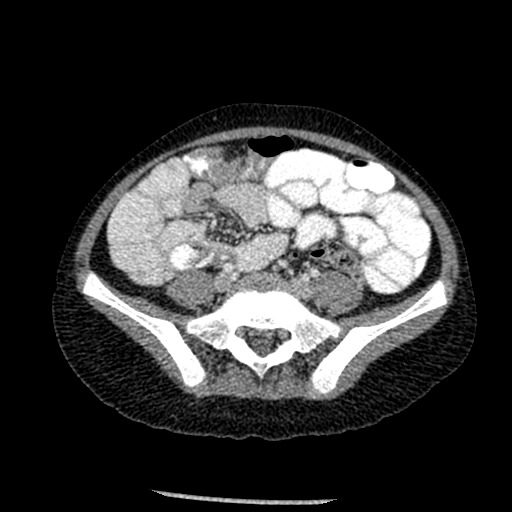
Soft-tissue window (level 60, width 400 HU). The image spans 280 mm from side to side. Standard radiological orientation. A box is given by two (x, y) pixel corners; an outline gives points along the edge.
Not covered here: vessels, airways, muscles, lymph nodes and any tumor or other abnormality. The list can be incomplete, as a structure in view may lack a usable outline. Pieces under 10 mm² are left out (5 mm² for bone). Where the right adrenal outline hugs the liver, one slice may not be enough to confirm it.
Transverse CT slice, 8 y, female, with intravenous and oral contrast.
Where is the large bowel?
At (171, 242)-(201, 272); (182, 143)-(241, 184); outline (319, 245) (340, 246) (353, 251) (363, 274) (365, 281) (364, 285) (360, 287) (341, 271) (316, 262) (313, 259) (311, 252).
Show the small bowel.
Outline (272, 134) (293, 136) (375, 160) (412, 192) (431, 230) (427, 262) (413, 283) (395, 293) (375, 291) (368, 284) (358, 253) (337, 243) (323, 243) (288, 253) (257, 271) (242, 272) (229, 256) (192, 242) (182, 242) (170, 253) (171, 277) (153, 286) (131, 280) (112, 263) (106, 246) (110, 213) (118, 200) (155, 165) (174, 156) (194, 181) (209, 185) (228, 184) (239, 175) (248, 160) (248, 142).
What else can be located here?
- Bone: outline (90, 274) (93, 274) (113, 295) (131, 308) (150, 317) (170, 322) (202, 368) (204, 375) (201, 380) (192, 386) (188, 385) (184, 381) (177, 364) (156, 335) (126, 313) (85, 293) (83, 291) (84, 286); outline (246, 291) (285, 292) (296, 298) (310, 313) (339, 327) (337, 336) (330, 334) (317, 343) (314, 341) (315, 346) (308, 351) (294, 351) (287, 360) (271, 365) (260, 376) (227, 348) (217, 348) (187, 330) (188, 322) (217, 311) (235, 294) with a hole (239, 325) (260, 329) (281, 327) (289, 330) (292, 338) (274, 353) (260, 358) (234, 335); outline (439, 281) (444, 287) (443, 292) (446, 299) (444, 304) (403, 321) (369, 341) (345, 365) (333, 388) (323, 393) (314, 386) (312, 380) (314, 372) (323, 359) (336, 348) (351, 329) (377, 325) (395, 318) (417, 302)
- Body surface (skin): outline (244, 102) (313, 106) (357, 123) (395, 151) (428, 182) (446, 206) (461, 236) (475, 299) (476, 329) (471, 348) (460, 366) (423, 397) (403, 411) (369, 427) (283, 441) (169, 433) (132, 421) (101, 401) (73, 372) (58, 345) (52, 322) (56, 272) (70, 232) (90, 199) (121, 166) (165, 133) (208, 110)